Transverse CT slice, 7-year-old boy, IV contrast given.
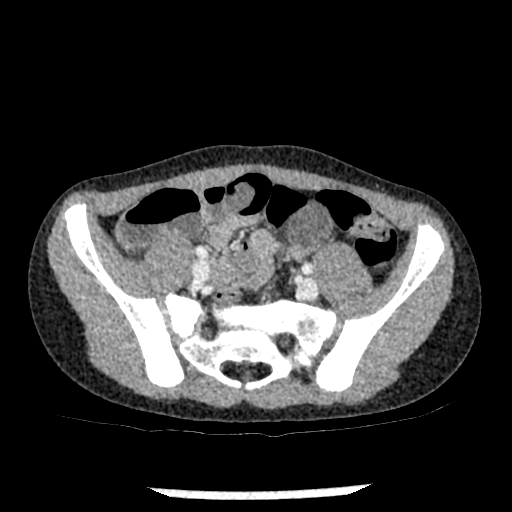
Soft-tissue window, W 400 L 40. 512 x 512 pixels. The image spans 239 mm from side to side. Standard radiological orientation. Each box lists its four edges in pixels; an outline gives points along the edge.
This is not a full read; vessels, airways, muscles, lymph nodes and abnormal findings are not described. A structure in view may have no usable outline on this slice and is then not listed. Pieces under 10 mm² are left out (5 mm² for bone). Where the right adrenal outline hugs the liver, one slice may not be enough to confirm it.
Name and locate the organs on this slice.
| Label | Position |
|---|---|
| Small intestine | outline (213, 185) (221, 185) (224, 189) (222, 207) (227, 216) (238, 219) (259, 217) (259, 222) (238, 229) (220, 251) (203, 243) (195, 245) (187, 237) (174, 233) (163, 233) (149, 246) (136, 252) (128, 252) (121, 246) (115, 233) (118, 219) (150, 190) (159, 187) (200, 189); outline (260, 228) (266, 229) (281, 243) (281, 246) (274, 254) (275, 268) (269, 279) (255, 290) (247, 290) (230, 281) (221, 283) (217, 287) (212, 283) (206, 283) (211, 274) (211, 256) (220, 257) (229, 254) (237, 268) (246, 276) (250, 276) (258, 270) (260, 266) (259, 258) (251, 235); left=287, top=246, right=318, bottom=261 |
| Large intestine | left=213, top=284, right=242, bottom=305; outline (253, 171) (262, 172) (276, 183) (298, 192) (340, 189) (364, 198) (395, 229) (398, 237) (395, 257) (385, 269) (374, 271) (358, 257) (354, 235) (349, 232) (342, 230) (322, 243) (303, 246) (291, 243) (261, 215) (230, 215) (224, 206) (226, 187) (236, 178); left=235, top=239, right=257, bottom=274 |
| Bones | outline (75, 204) (85, 204) (90, 238) (102, 267) (112, 281) (129, 296) (154, 298) (183, 372) (179, 383) (164, 387) (150, 380) (139, 342) (125, 314) (73, 248) (64, 214); outline (170, 293) (199, 304) (202, 313) (187, 337) (197, 335) (206, 342) (214, 341) (222, 332) (246, 328) (241, 324) (230, 325) (216, 315) (216, 311) (232, 306) (262, 306) (287, 300) (331, 311) (336, 319) (332, 332) (318, 351) (307, 357) (308, 365) (295, 358) (302, 347) (294, 333) (269, 334) (277, 351) (290, 361) (291, 368) (285, 377) (273, 379) (265, 385) (252, 389) (246, 387) (247, 383) (262, 380) (272, 373) (269, 363) (249, 359) (222, 361) (219, 371) (240, 383) (239, 387) (234, 387) (199, 370) (180, 351) (180, 344) (185, 339) (171, 326) (166, 305) (166, 296); outline (426, 224) (439, 234) (444, 245) (437, 262) (426, 278) (373, 335) (359, 359) (351, 384) (341, 391) (320, 387) (316, 381) (316, 372) (334, 347) (345, 321) (375, 313) (394, 296) (407, 273) (418, 226) |
| Skin surface | outline (215, 145) (309, 148) (418, 190) (443, 206) (469, 245) (481, 291) (477, 332) (455, 372) (422, 399) (384, 413) (326, 421) (263, 424) (187, 421) (145, 413) (104, 400) (65, 375) (44, 348) (28, 301) (30, 253) (46, 214) (65, 191) (79, 182) |